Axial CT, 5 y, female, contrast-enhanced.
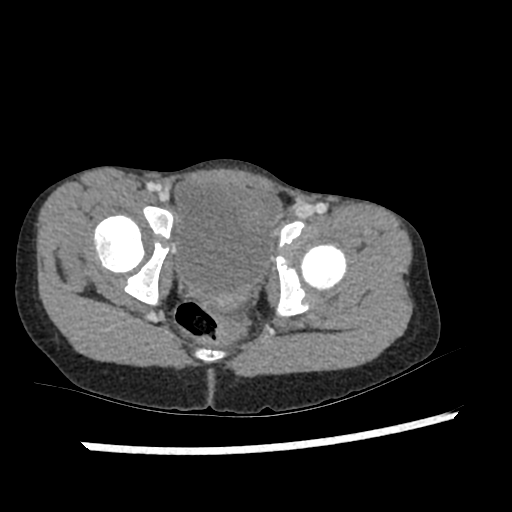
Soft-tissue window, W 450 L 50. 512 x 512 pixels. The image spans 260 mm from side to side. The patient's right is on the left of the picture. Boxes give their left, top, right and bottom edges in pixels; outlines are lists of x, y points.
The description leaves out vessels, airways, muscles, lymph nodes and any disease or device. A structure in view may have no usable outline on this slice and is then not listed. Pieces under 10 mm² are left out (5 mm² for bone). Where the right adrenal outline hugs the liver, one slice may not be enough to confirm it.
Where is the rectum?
Outline (185, 299) (194, 300) (225, 313) (244, 311) (249, 315) (249, 326) (242, 337) (230, 345) (212, 347) (198, 343) (184, 335) (172, 319) (174, 307).
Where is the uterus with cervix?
Outline (252, 285) (253, 296) (250, 303) (244, 308) (230, 311) (215, 308) (200, 301) (190, 294) (190, 290) (192, 290) (206, 295) (224, 296) (243, 290).
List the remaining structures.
Bladder: outline (178, 180) (260, 189) (279, 199) (282, 216) (271, 261) (256, 281) (228, 293) (209, 294) (181, 280) (176, 269) (174, 184)
Head of the right femur: outline (115, 215) (128, 217) (137, 225) (141, 232) (144, 255) (133, 268) (125, 272) (113, 272) (101, 264) (94, 240) (97, 225) (102, 220)
Head of the left femur: outline (328, 244) (338, 247) (343, 252) (346, 259) (346, 269) (343, 277) (335, 285) (328, 288) (318, 288) (309, 284) (304, 279) (301, 272) (301, 264) (305, 255) (312, 248)
Remaining bones: outline (156, 243) (159, 243) (163, 248) (168, 248) (168, 251) (163, 259) (158, 276) (157, 301) (154, 304) (150, 304) (134, 297) (124, 288) (127, 285) (128, 278) (136, 274) (149, 261) (153, 255) (155, 249) (154, 245); outline (147, 206) (161, 208) (168, 211) (171, 214) (172, 224) (169, 237) (167, 238) (159, 233) (154, 232) (143, 211) (144, 208); left=196, top=350, right=223, bottom=360; outline (278, 256) (281, 256) (285, 260) (285, 264) (287, 267) (292, 268) (298, 277) (300, 287) (304, 292) (304, 296) (301, 300) (301, 303) (303, 305) (306, 304) (308, 307) (305, 311) (292, 315) (281, 315) (278, 312) (278, 304) (280, 301) (281, 291) (279, 272) (276, 264) (276, 258); left=280, top=221, right=304, bottom=246
Body surface (skin): outline (210, 160) (247, 162) (298, 188) (372, 202) (408, 222) (423, 245) (439, 314) (439, 334) (430, 354) (401, 375) (372, 389) (290, 413) (237, 415) (219, 411) (146, 410) (109, 401) (66, 378) (30, 338) (16, 304) (17, 244) (30, 207) (54, 183) (90, 168) (119, 166) (168, 171)